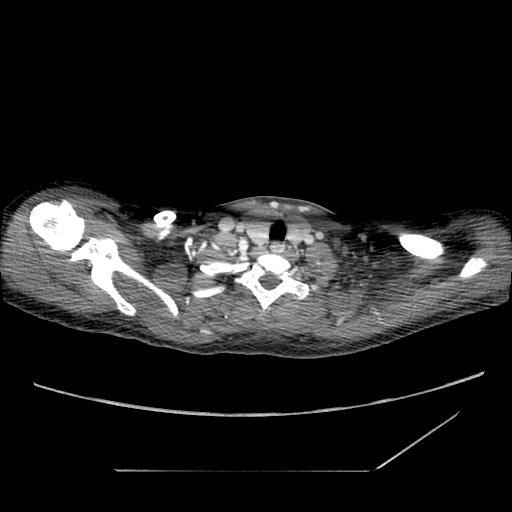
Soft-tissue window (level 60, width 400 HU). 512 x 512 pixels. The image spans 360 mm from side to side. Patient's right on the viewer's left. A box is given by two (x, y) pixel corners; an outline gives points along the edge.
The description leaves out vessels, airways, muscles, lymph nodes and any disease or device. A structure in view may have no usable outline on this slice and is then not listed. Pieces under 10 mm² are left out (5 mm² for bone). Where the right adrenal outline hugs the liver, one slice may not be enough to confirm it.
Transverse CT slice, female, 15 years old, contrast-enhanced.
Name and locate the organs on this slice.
[{"structure": "vertebral canal", "location": ["(262, 274)-(276, 288)"]},
{"structure": "esophagus", "location": ["(269, 242)-(285, 253)"]},
{"structure": "bone", "location": ["outline (64, 200) (71, 205) (75, 214) (83, 220) (84, 229) (79, 241) (73, 247) (68, 250) (59, 250) (52, 248) (33, 230) (29, 219) (32, 210) (39, 204) (47, 202) (54, 205) (57, 203) (59, 204)", "outline (90, 238) (109, 238) (113, 240) (117, 247) (119, 258) (144, 279) (167, 294) (175, 304) (177, 313) (174, 315) (161, 297) (143, 282) (115, 269) (111, 273) (113, 287) (135, 311) (131, 315) (120, 310) (116, 301) (92, 281) (91, 270) (93, 265) (90, 260) (84, 258) (71, 261) (72, 253) (88, 242)", "outline (162, 211) (173, 212) (175, 218) (171, 223) (158, 227) (154, 220) (154, 216)", "(194, 288)-(222, 297)", "outline (211, 262) (222, 262) (232, 265) (247, 262) (248, 265) (245, 269) (241, 271) (220, 271) (213, 275) (208, 275) (204, 273) (200, 269) (200, 267) (202, 265) (206, 266)", "outline (266, 253) (281, 256) (289, 263) (289, 267) (286, 271) (288, 273) (293, 271) (289, 277) (302, 284) (306, 284) (308, 287) (308, 292) (304, 297) (300, 298) (294, 293) (284, 292) (264, 309) (253, 292) (241, 282) (236, 281) (236, 279) (240, 278) (258, 262) (258, 258) (261, 255) with a hole (261, 265) (267, 270) (268, 269) (281, 275) (280, 277) (283, 281) (272, 290) (264, 289) (258, 281) (258, 278) (264, 272) (260, 267)", "outline (405, 234) (415, 234) (428, 237) (440, 244) (442, 252) (434, 258) (424, 258) (414, 255) (401, 244) (400, 237)", "outline (472, 258) (482, 259) (485, 265) (479, 271) (469, 276) (463, 277) (461, 275) (462, 270)"]},
{"structure": "body surface (skin)", "location": ["outline (66, 181) (110, 186) (194, 207) (214, 206) (254, 196) (285, 196) (306, 200) (354, 218) (415, 216) (466, 208) (490, 209) (503, 215) (510, 223) (510, 293) (495, 307) (384, 345) (313, 359) (189, 353) (116, 335) (74, 329) (27, 313) (9, 303) (1, 293) (2, 214) (24, 192) (43, 184)"]}]